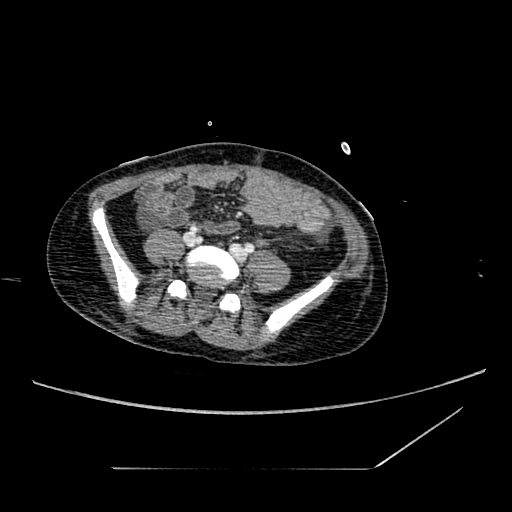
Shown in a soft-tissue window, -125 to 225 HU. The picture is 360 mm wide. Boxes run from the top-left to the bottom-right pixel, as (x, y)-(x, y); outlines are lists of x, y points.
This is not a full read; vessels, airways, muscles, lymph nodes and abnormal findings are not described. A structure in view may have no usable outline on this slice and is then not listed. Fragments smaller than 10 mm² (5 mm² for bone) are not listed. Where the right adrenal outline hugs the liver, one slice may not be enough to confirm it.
Transverse CT slice, female, 15 years old, contrast-enhanced.
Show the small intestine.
Outline (216, 168) (255, 169) (275, 180) (309, 189) (320, 197) (330, 216) (322, 228) (314, 232) (302, 231) (294, 225) (256, 225) (240, 207) (246, 201) (239, 193) (244, 180) (238, 175) (232, 180) (218, 181) (214, 187) (195, 185) (194, 202) (185, 209) (190, 213) (189, 219) (182, 226) (148, 230) (140, 227) (138, 206) (134, 200) (134, 193) (139, 187) (170, 172) (187, 169) (206, 172); (201, 219)-(240, 234); 38.9 cm².
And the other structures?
- Bones: outline (99, 208) (101, 208) (103, 211) (105, 226) (113, 247) (137, 280) (135, 287) (135, 296) (128, 302) (119, 294) (118, 282) (111, 256) (100, 233) (93, 222) (94, 212); (168, 280)-(186, 298); outline (200, 246) (212, 246) (229, 254) (237, 266) (237, 275) (231, 279) (227, 279) (221, 275) (223, 273) (222, 270) (212, 263) (195, 261) (193, 263) (194, 264) (191, 265) (191, 263) (188, 261) (188, 256) (190, 252); (220, 293)-(239, 311); outline (327, 277) (329, 277) (332, 280) (332, 282) (325, 291) (300, 308) (280, 328) (273, 331) (269, 329) (266, 322) (277, 309) (308, 292)
- Skin surface: outline (206, 142) (247, 144) (301, 158) (332, 177) (369, 212) (383, 253) (387, 297) (378, 327) (357, 349) (332, 359) (289, 367) (218, 363) (132, 343) (90, 322) (61, 299) (50, 279) (46, 248) (52, 224) (68, 198) (94, 176) (120, 164)